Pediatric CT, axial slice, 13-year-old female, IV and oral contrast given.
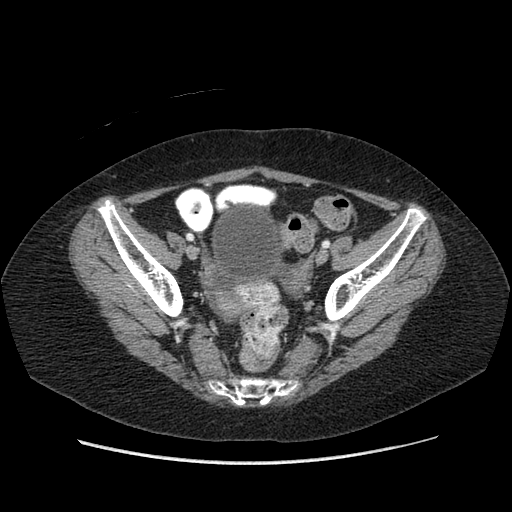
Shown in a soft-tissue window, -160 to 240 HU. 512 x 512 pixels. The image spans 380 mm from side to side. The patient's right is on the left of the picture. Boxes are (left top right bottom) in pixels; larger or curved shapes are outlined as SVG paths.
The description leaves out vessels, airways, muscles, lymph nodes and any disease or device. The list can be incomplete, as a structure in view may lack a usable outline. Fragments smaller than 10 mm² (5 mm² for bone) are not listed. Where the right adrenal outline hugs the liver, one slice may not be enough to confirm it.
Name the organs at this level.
Large intestine, urinary bladder and small intestine.
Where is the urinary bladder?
Outline M237 205L261 208L270 216L276 231L277 259L273 267L258 278L241 279L230 276L219 267L214 257L212 247L214 226L224 212Z; 22.5 cm².
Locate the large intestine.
At (174 187 213 232); outline M262 281H271L276 285L280 299L289 313V321L278 336L279 350L272 366L267 371L252 373L240 364V349L243 340L240 317L254 307L240 297L236 286Z; outline M331 195L344 196L351 204L352 217L347 228L343 231L335 232L321 226L314 233V245L310 251L304 254L286 251L282 246L279 231V223L282 218L290 212L304 215L311 209L316 199Z; 41.1 cm².
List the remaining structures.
- Small intestine: (216 184 277 212); 6.2 cm²
- Bones: outline M107 200L113 205L122 222L140 245L173 276L182 298V306L177 315L171 316L159 308L121 258L99 210L106 204Z; (211 379 297 405); outline M412 208L419 210L425 219L419 224L395 265L344 316L331 320L325 310V299L330 286L338 277L371 257L395 233L405 219L408 210Z
- Skin surface: outline M277 128L328 130L374 144L428 178L475 225L495 253L510 288L499 332L483 369L460 385L370 427L297 443H217L149 433L94 413L35 380L24 363L12 332L1 292V275L37 220L61 197L92 176L166 140L206 130Z